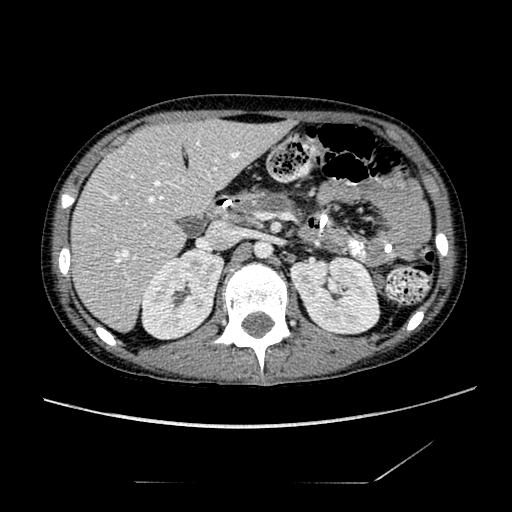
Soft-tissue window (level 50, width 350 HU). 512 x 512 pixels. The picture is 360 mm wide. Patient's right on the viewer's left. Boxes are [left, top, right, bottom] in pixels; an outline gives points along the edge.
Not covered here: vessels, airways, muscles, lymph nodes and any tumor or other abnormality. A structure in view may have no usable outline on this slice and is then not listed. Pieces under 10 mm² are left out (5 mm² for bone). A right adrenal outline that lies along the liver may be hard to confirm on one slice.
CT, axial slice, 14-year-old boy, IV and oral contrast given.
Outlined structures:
Liver at outline 214,119 247,124 284,120 298,122 217,190 201,212 185,215 176,221 186,237 185,243 150,276 133,326 127,331 118,331 89,311 74,285 70,230 80,195 101,160 138,130 153,125; 112.4 cm². The right kidney is at outline 193,249 218,255 223,259 211,310 188,333 169,339 155,337 145,329 142,321 142,302 146,288 161,267; 26.0 cm². Gallbladder: [179, 216, 206, 237]; 2.2 cm². Duodenum at [205, 194, 242, 218]; 2.9 cm². Pancreas: outline 247,189 262,189 281,192 289,197 293,208 289,212 255,211 252,214 252,217 260,223 259,227 257,228 237,223 230,218 230,214 235,208 244,202 243,193; 7.1 cm². Spinal canal at [243, 313, 270, 336]. Large intestine: [266, 126, 322, 183]; [385, 249, 434, 306]; 20.5 cm². The left kidney is at outline 337,256 361,263 367,269 373,284 379,319 361,333 338,334 319,326 311,318 290,274 290,267 295,262 330,262; 25.9 cm². Small intestine at outline 325,122 369,125 400,151 409,171 421,182 429,204 433,233 412,259 392,259 367,267 355,257 309,247 298,239 296,216 304,209 326,207 337,211 362,242 369,237 380,218 379,212 368,204 337,200 321,202 319,193 326,178 321,171 324,147 318,128; 61.5 cm². Bones at [59, 249, 70, 273]; [62, 194, 73, 207]; [96, 327, 115, 345]; outline 253,264 273,271 286,287 284,320 289,333 265,349 262,367 251,347 240,347 233,342 228,344 216,342 229,321 225,300 228,282 236,272 with a hole 255,310 264,311 275,322 261,338 250,336 240,325 242,320; [407, 312, 423, 329]; [436, 234, 447, 255]. The skin surface is at outline 202,94 269,94 346,102 396,118 423,139 453,184 467,242 467,263 461,291 453,309 430,339 408,356 381,367 321,383 270,387 168,383 112,369 80,347 54,313 42,280 42,231 54,187 74,155 110,123 158,102.